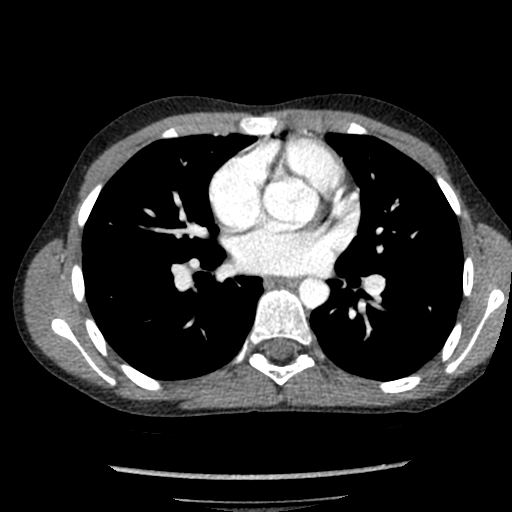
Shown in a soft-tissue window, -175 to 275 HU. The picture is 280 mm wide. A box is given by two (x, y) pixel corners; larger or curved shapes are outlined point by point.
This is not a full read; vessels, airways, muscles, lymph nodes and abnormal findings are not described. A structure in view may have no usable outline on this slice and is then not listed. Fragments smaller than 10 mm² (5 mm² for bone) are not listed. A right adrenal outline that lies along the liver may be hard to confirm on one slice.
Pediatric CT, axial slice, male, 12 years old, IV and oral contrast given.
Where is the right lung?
Outline (230, 134) (248, 136) (252, 141) (225, 160) (209, 179) (207, 200) (216, 232) (213, 234) (204, 225) (188, 218) (175, 189) (171, 194) (177, 218) (183, 226) (146, 228) (171, 234) (177, 239) (184, 236) (199, 238) (220, 247) (224, 257) (210, 271) (216, 282) (240, 276) (260, 278) (262, 291) (255, 302) (253, 321) (237, 352) (221, 366) (193, 377) (152, 377) (134, 367) (113, 348) (92, 314) (84, 281) (84, 228) (107, 183) (145, 147) (158, 140) (202, 135) (224, 138) with a hole (144, 207) (150, 208) (156, 216) (152, 218) (146, 214) with a hole (191, 257) (197, 257) (205, 270) (194, 275) (198, 292) (182, 293) (174, 287) (169, 267).
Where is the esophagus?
At (278, 278)-(298, 287).
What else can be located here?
- Spinal canal: outline (276, 338) (285, 338) (291, 343) (292, 351) (288, 357) (284, 359) (276, 359) (270, 355) (269, 345)
- Left lung: outline (328, 134) (370, 136) (412, 160) (433, 179) (457, 222) (462, 257) (461, 297) (453, 325) (431, 357) (415, 370) (395, 379) (366, 377) (335, 363) (323, 349) (310, 322) (312, 313) (330, 299) (332, 281) (338, 281) (342, 290) (348, 287) (347, 277) (339, 275) (336, 270) (336, 262) (357, 236) (362, 217) (360, 187) (344, 157) (327, 141) with a hole (396, 197) (400, 199) (400, 205) (391, 213) (389, 206) with a hole (378, 225) (382, 225) (384, 231) (376, 236) (373, 232) with a hole (377, 243) (384, 245) (381, 254) (375, 252) with a hole (370, 273) (381, 273) (386, 278) (382, 297) (387, 311) (381, 312) (369, 305) (366, 308) (373, 330) (365, 341) (362, 318) (359, 315) (350, 320) (347, 307) (360, 295) (349, 289) (359, 284) (360, 275)
- Heart: outline (292, 133) (321, 140) (339, 157) (357, 194) (358, 222) (349, 242) (322, 267) (298, 274) (259, 271) (241, 262) (229, 247) (212, 209) (210, 184) (216, 172) (241, 151) (272, 136)
- Skeleton: outline (56, 318) (62, 319) (68, 325) (82, 349) (104, 374) (114, 380) (115, 382) (113, 384) (104, 379) (88, 363) (82, 352) (71, 340) (59, 335) (52, 329) (51, 323); outline (75, 266) (77, 266) (80, 269) (83, 279) (83, 295) (81, 300) (79, 301) (74, 295) (71, 283) (72, 269); outline (98, 185) (100, 186) (100, 188) (93, 205) (85, 221) (82, 225) (80, 225) (78, 223) (78, 214) (80, 208) (84, 200); outline (87, 320) (91, 320) (100, 332) (105, 343) (105, 355) (95, 346) (89, 336) (86, 328); outline (123, 365) (129, 366) (154, 380) (159, 387) (157, 389) (151, 390) (138, 385) (126, 375) (122, 369); (163, 128)-(177, 136); outline (266, 117) (273, 118) (276, 121) (276, 124) (273, 129) (268, 134) (249, 133) (241, 125) (241, 122) (246, 118); outline (275, 290) (285, 290) (293, 294) (300, 301) (307, 327) (306, 332) (310, 337) (309, 343) (304, 344) (292, 337) (283, 335) (263, 338) (255, 343) (250, 338) (255, 328) (261, 299) (267, 293); outline (254, 354) (262, 355) (269, 364) (279, 367) (291, 365) (297, 360) (299, 356) (304, 354) (311, 358) (314, 363) (312, 366) (304, 368) (301, 371) (293, 374) (282, 384) (279, 384) (270, 376) (260, 371) (250, 363) (250, 358); (348, 123)-(365, 133); outline (408, 377) (419, 378) (419, 381) (410, 389) (399, 392) (385, 392) (381, 387) (381, 385) (385, 382) (390, 382); (438, 177)-(460, 213); outline (458, 324) (461, 327) (458, 342) (450, 356) (445, 360) (442, 357) (445, 343) (454, 328); outline (494, 289) (498, 289) (501, 291) (504, 296) (504, 300) (484, 320) (473, 344) (455, 369) (451, 372) (446, 371) (448, 365) (455, 361) (468, 346) (484, 317) (489, 295); (463, 258)-(473, 295)
- Outer skin contour: outline (332, 93) (376, 98) (403, 108) (428, 123) (450, 145) (477, 187) (510, 227) (510, 301) (491, 355) (472, 383) (440, 407) (417, 413) (260, 411) (148, 417) (119, 411) (92, 399) (57, 378) (36, 360) (23, 342) (14, 318) (12, 300) (16, 275) (26, 250) (51, 211) (78, 157) (102, 128) (132, 108) (170, 96) (193, 95) (246, 104) (271, 104)